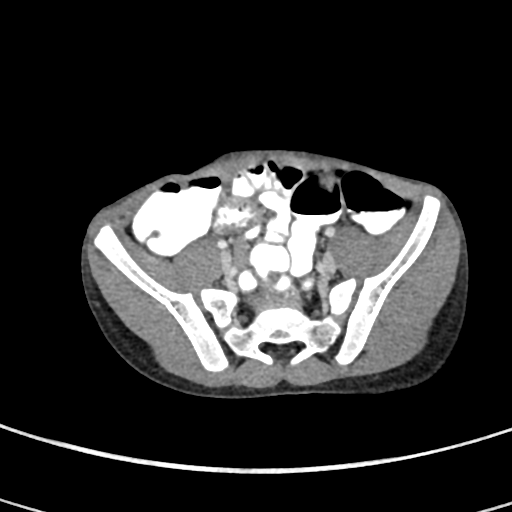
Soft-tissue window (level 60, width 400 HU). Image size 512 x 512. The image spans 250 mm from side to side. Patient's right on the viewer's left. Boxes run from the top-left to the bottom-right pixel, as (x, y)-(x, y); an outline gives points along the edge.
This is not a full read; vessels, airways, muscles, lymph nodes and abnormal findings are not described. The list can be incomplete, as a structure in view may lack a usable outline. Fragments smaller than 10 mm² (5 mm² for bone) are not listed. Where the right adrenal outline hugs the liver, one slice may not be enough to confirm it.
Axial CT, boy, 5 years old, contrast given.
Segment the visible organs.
Large intestine at outline (207, 174) (216, 174) (222, 179) (209, 230) (169, 257) (156, 255) (145, 248) (132, 233) (131, 224) (149, 195) (164, 182) (181, 182); outline (313, 167) (366, 170) (403, 196) (407, 201) (407, 211) (393, 228) (379, 235) (370, 234) (349, 214) (342, 213) (336, 222) (319, 229) (312, 257) (315, 273) (312, 289) (304, 292) (291, 286) (277, 293) (261, 283) (251, 265) (250, 252) (258, 242) (281, 245) (288, 240) (292, 219) (288, 197) (302, 179) (304, 170). The small intestine is at outline (265, 159) (296, 166) (303, 173) (287, 195) (290, 217) (287, 239) (284, 242) (260, 240) (251, 247) (248, 263) (259, 286) (242, 293) (237, 285) (233, 238) (230, 235) (211, 235) (210, 230) (223, 188) (223, 173). Skeleton at outline (106, 225) (111, 228) (128, 255) (154, 281) (172, 292) (192, 295) (223, 352) (227, 361) (226, 367) (219, 371) (206, 369) (188, 336) (168, 309) (133, 282) (94, 243) (100, 230); (201, 289)-(236, 327); outline (282, 307) (295, 309) (310, 321) (320, 321) (330, 317) (338, 325) (339, 332) (327, 350) (316, 351) (293, 364) (292, 359) (307, 347) (303, 341) (292, 340) (281, 343) (262, 341) (257, 348) (271, 358) (272, 362) (267, 364) (238, 354) (224, 338) (226, 332) (232, 327) (245, 330) (264, 310); (329, 278)-(355, 314); outline (428, 195) (439, 201) (439, 209) (426, 244) (391, 287) (362, 348) (350, 362) (339, 363) (336, 356) (344, 342) (348, 320) (358, 300) (364, 280) (381, 273) (395, 259) (412, 233) (422, 211) (424, 198). The outer skin contour is at outline (250, 148) (285, 148) (325, 154) (350, 164) (421, 180) (439, 189) (450, 200) (465, 234) (469, 289) (457, 342) (436, 371) (418, 383) (369, 395) (288, 394) (254, 399) (210, 399) (180, 393) (155, 383) (131, 367) (112, 348) (92, 314) (82, 283) (82, 244) (93, 218) (105, 206) (145, 184) (190, 172) (227, 152).